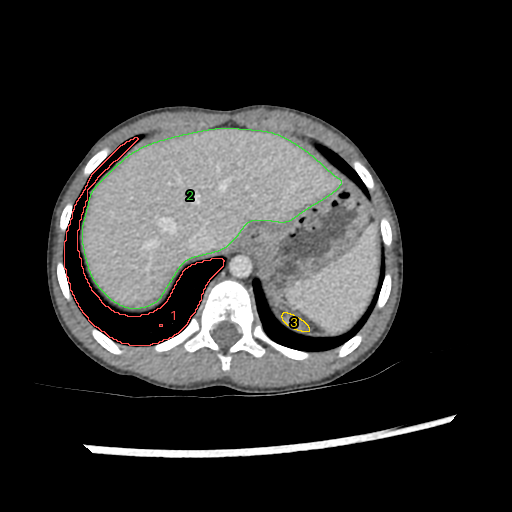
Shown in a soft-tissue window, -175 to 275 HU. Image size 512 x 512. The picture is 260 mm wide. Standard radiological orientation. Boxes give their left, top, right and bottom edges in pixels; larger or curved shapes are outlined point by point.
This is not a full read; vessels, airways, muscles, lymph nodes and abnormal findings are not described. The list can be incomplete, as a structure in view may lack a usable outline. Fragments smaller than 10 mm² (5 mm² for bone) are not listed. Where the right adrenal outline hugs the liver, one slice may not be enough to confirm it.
Transverse CT slice, female aged 5, IV contrast given.
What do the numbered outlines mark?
1: right lung
2: liver
3: left kidney
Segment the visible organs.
[{"structure": "right lung", "location": ["outline (134, 137) (138, 139) (87, 190) (77, 231) (77, 249) (91, 289) (115, 312) (139, 316) (159, 308) (167, 300) (182, 271) (191, 264) (211, 258) (224, 260) (223, 266) (205, 286) (187, 324) (172, 337) (150, 345) (121, 343) (94, 326) (78, 306) (64, 268) (64, 241) (76, 201) (91, 174) (120, 145)"], "area": "about 18.1 cm² on this slice"},
{"structure": "liver", "location": ["outline (215, 128) (278, 134) (307, 151) (339, 178) (341, 184) (289, 221) (252, 220) (226, 247) (186, 260) (156, 302) (140, 308) (119, 305) (95, 283) (84, 254) (82, 225) (92, 190) (118, 163) (139, 148) (174, 136)"], "area": "about 70.5 cm² on this slice"},
{"structure": "spinal canal", "location": ["left=210, top=320, right=243, bottom=347"]},
{"structure": "esophagus", "location": ["left=239, top=222, right=270, bottom=244"], "area": "about 1.4 cm² on this slice"},
{"structure": "left lung", "location": ["outline (255, 280) (259, 282) (265, 301) (273, 316) (285, 328) (296, 334) (311, 338) (332, 338) (349, 332) (364, 315) (365, 319) (360, 327) (347, 340) (335, 347) (319, 351) (306, 351) (288, 347) (272, 339) (264, 330) (254, 294) (253, 282)", "outline (319, 147) (326, 148) (343, 160) (358, 176) (362, 186) (357, 184) (334, 165) (322, 153)"], "area": "about 5.8 cm² on this slice"},
{"structure": "stomach", "location": ["outline (344, 184) (355, 186) (365, 198) (371, 216) (368, 223) (337, 259) (298, 279) (283, 293) (276, 292) (268, 284) (264, 269) (266, 243) (273, 226) (294, 220)"], "area": "about 16.6 cm² on this slice"},
{"structure": "left adrenal gland", "location": ["left=272, top=292, right=296, bottom=310"]},
{"structure": "left kidney", "location": ["left=281, top=312, right=309, bottom=331"]},
{"structure": "spleen", "location": ["outline (370, 223) (376, 226) (378, 240) (373, 290) (352, 324) (336, 333) (327, 331) (295, 307) (287, 299) (286, 292) (300, 280) (323, 270) (342, 257)"], "area": "about 13.6 cm² on this slice"},
{"structure": "skeleton", "location": ["left=57, top=264, right=69, bottom=298", "left=60, top=205, right=71, bottom=229", "left=84, top=150, right=107, bottom=173", "left=92, top=330, right=121, bottom=354", "outline (193, 319) (197, 322) (198, 329) (172, 348) (160, 352) (156, 350) (156, 346) (181, 333)", "outline (227, 281) (241, 286) (250, 299) (253, 316) (251, 336) (264, 350) (264, 353) (259, 357) (243, 349) (235, 352) (230, 351) (230, 348) (243, 336) (240, 326) (231, 319) (220, 320) (214, 323) (209, 330) (211, 338) (218, 347) (216, 350) (203, 346) (191, 352) (184, 346) (202, 328) (202, 312) (210, 292) (217, 285)", "left=219, top=355, right=231, bottom=370", "outline (257, 326) (260, 327) (264, 335) (272, 342) (286, 348) (304, 352) (307, 354) (307, 357) (302, 360) (296, 360) (288, 357) (266, 341) (255, 336) (254, 330)", "left=339, top=336, right=361, bottom=356", "left=354, top=162, right=373, bottom=187", "left=378, top=275, right=391, bottom=307", "left=380, top=219, right=391, bottom=244"]},
{"structure": "outer skin contour", "location": ["outline (258, 105) (298, 110) (333, 126) (357, 148) (387, 193) (395, 211) (401, 240) (401, 288) (387, 333) (365, 360) (337, 380) (315, 389) (275, 395) (250, 395) (224, 388) (166, 389) (104, 367) (74, 343) (63, 328) (52, 302) (48, 277) (50, 231) (56, 205) (66, 184) (106, 134) (139, 114) (173, 106) (229, 110)"]}]